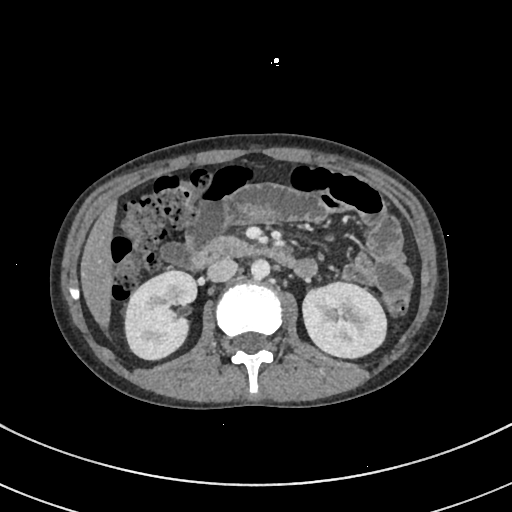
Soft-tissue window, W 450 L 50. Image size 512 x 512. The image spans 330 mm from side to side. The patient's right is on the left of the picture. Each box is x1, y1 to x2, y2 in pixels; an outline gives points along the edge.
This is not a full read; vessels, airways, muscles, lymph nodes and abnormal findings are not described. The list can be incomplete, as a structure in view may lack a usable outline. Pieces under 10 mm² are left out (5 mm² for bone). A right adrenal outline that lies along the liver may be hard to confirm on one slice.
Axial CT image, male, 5 years old, contrast given.
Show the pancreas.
At x1=216 y1=236 x2=247 y2=246.
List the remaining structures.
Liver: outline [114, 200, 116, 201, 116, 207, 108, 240, 110, 263, 108, 325, 104, 327, 94, 317, 84, 295, 81, 282, 81, 261, 84, 247, 95, 222]
Large intestine: outline [199, 167, 206, 168, 210, 177, 199, 193, 197, 217, 186, 227, 170, 229, 158, 248, 161, 258, 159, 268, 153, 272, 142, 270, 128, 299, 114, 300, 111, 296, 113, 264, 110, 243, 113, 236, 122, 233, 120, 221, 124, 216, 124, 204, 134, 196, 150, 194, 153, 181, 160, 175, 177, 175, 186, 180, 189, 173]; x1=381 y1=295 x2=409 y2=317
Right kidney: outline [168, 271, 182, 271, 195, 280, 195, 298, 167, 308, 173, 317, 187, 320, 187, 332, 181, 344, 171, 353, 157, 359, 146, 359, 137, 355, 128, 343, 125, 332, 126, 311, 137, 288]
Small intestine: outline [228, 163, 250, 166, 256, 174, 255, 183, 273, 182, 287, 186, 292, 168, 297, 164, 308, 164, 337, 170, 375, 187, 386, 210, 397, 219, 401, 228, 402, 251, 407, 258, 405, 264, 413, 276, 411, 291, 408, 294, 386, 294, 376, 286, 342, 278, 342, 269, 353, 263, 360, 251, 375, 260, 365, 243, 371, 226, 354, 209, 332, 212, 320, 223, 273, 221, 230, 224, 193, 255, 193, 271, 164, 260, 161, 246, 168, 241, 185, 242, 185, 230, 200, 215, 202, 192, 213, 173]; x1=294 y1=257 x2=317 y2=277
Duodenum: outline [212, 242, 218, 242, 238, 248, 278, 248, 287, 252, 295, 261, 291, 267, 288, 267, 263, 254, 241, 257, 223, 255, 215, 259, 205, 267, 200, 269, 196, 268, 193, 264, 193, 258]
Spinal canal: x1=236 y1=332 x2=266 y2=352
Left kidney: outline [335, 282, 353, 284, 364, 289, 376, 299, 383, 310, 386, 322, 384, 337, 367, 354, 357, 357, 333, 355, 318, 346, 308, 334, 302, 314, 305, 297, 312, 290]
Skeleton: x1=70 y1=289 x2=78 y2=298; outline [241, 284, 267, 288, 278, 299, 281, 309, 281, 323, 272, 333, 265, 334, 249, 330, 229, 336, 219, 326, 216, 311, 220, 301, 230, 288]; outline [264, 349, 271, 352, 273, 358, 270, 362, 263, 361, 259, 365, 257, 370, 257, 391, 251, 392, 249, 375, 245, 364, 235, 364, 231, 360, 231, 358, 239, 350, 251, 355, 256, 354]
Outer skin contour: outline [272, 133, 312, 136, 355, 148, 396, 171, 423, 195, 443, 232, 449, 276, 445, 313, 434, 338, 404, 372, 386, 385, 327, 405, 184, 409, 142, 401, 112, 387, 73, 351, 58, 326, 52, 308, 52, 251, 70, 208, 98, 179, 148, 152, 212, 136]